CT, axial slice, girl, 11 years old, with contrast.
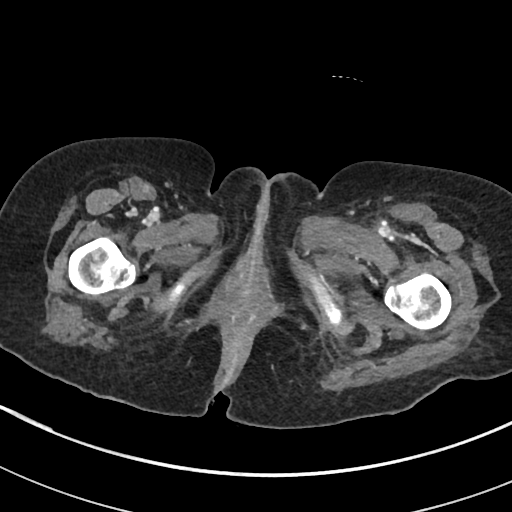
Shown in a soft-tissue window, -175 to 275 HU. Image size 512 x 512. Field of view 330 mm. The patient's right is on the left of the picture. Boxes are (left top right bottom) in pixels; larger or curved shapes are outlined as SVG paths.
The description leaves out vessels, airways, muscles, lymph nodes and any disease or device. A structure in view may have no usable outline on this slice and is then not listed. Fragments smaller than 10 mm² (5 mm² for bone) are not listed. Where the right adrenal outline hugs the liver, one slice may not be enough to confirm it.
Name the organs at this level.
Upper right femur and upper left femur.
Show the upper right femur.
Outline M98 238H106L111 241L124 258L133 264L135 270L134 279L126 287L91 294L78 289L72 284L69 278L70 256L81 246Z.
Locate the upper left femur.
Outline M423 274L434 276L444 286L450 297V309L445 319L440 324L428 328H419L412 325L399 314L390 310L384 303V296L390 286H399L415 276Z.
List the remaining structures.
Remaining bones: (172 284 183 296); outline M324 296L328 298V300L340 313V318L337 323H333L326 312V308L324 306L325 303L321 301V297Z
Body surface (skin): outline M124 136L175 138L197 144L210 155L221 175L251 167L267 174L294 173L321 184L347 166L376 160L464 172L510 190V375L453 381L413 407L392 415L324 427L265 429L235 424L222 401L194 417H172L102 399L37 373L0 346L1 202L24 173L50 152L83 140Z